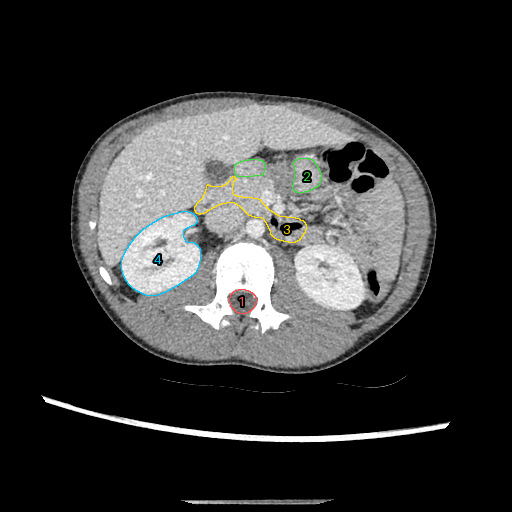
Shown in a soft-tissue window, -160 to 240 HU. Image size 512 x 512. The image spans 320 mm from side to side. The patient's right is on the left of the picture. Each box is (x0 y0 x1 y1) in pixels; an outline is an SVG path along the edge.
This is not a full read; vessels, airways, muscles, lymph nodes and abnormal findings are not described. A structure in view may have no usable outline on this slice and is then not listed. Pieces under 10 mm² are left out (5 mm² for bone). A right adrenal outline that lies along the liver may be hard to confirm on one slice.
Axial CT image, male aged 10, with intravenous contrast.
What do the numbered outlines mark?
1: spinal canal
2: stomach
3: duodenum
4: right kidney
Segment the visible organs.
- Liver: outline M251 104L277 105L294 110L353 139L291 148L262 145L232 163L220 157L206 158L202 163L204 188L200 197L190 206L144 225L126 243L118 262L108 265L98 244L99 198L105 176L118 154L140 132L162 120Z
- Right kidney: outline M181 211L191 212L197 217V222L183 231L185 240L194 242L200 248V261L196 272L157 295H145L135 290L127 283L121 270V259L126 248L143 228L163 216Z
- Duodenum: outline M232 176L236 178L232 185V192L235 195L258 198L270 210L280 216L295 217L303 220L306 224V229L301 238L295 242L274 238L262 218L248 215L233 202L219 204L204 213H196L194 206L202 197L206 185L221 186Z
- Gallbladder: outline M209 159L222 160L229 166L231 173L229 178L225 182L221 184H210L206 181L204 177V163Z
- Spinal canal: outline M238 289L248 290L255 295V306L246 313L236 312L230 306V294Z
- Stomach: outline M248 159H258L264 162L265 168L262 175L237 176L234 173V165L240 161Z; outline M298 158L312 159L319 168L321 173L319 185L313 189L304 192H296L292 189L294 180L293 162Z
- Pancreas: outline M248 177L269 178L273 183V189H263L258 197L235 193L234 184L236 180L239 178Z
- Small intestine: outline M273 161L291 164L290 188L297 194L323 186L332 198L356 200L391 179L395 181L403 197L405 223L397 274L387 294L380 269L375 265L360 269L343 247L329 242L297 245L310 224L342 229L348 220L331 203L294 201L277 193L274 181L266 175L267 164Z
- Left kidney: outline M311 244L337 246L354 261L365 292L358 306L344 311L327 309L302 291L296 275L295 255L300 249Z
- Large intestine: outline M353 141H362L377 151L387 162L392 175L362 196L350 199L337 198L332 196L325 187L323 172L316 159V152L328 144Z; outline M370 266H373L378 269L385 285V296L381 301L377 303H373L369 300L364 280L362 277V271Z
- Bones: (90 222 95 228); (99 267 111 283); outline M241 242L262 247L271 258L274 280L269 292L270 303L277 312L288 316L276 328L270 326L262 332L260 321L250 315L258 298L248 289L237 288L227 295V302L232 312L221 318L228 323L223 325L221 320L217 329L185 308L187 305L205 306L213 301L216 294L215 268L218 259L228 247Z
- Skin surface: outline M200 92H251L333 104L363 118L386 134L411 158L425 179L435 212V241L423 289L409 310L391 327L340 363L307 373H280L243 365H193L164 359L144 349L124 333L105 312L88 285L76 260L70 232L74 183L86 154L109 128L127 116L165 100Z